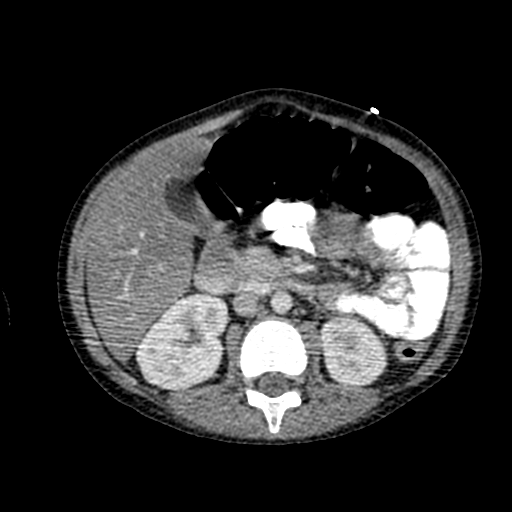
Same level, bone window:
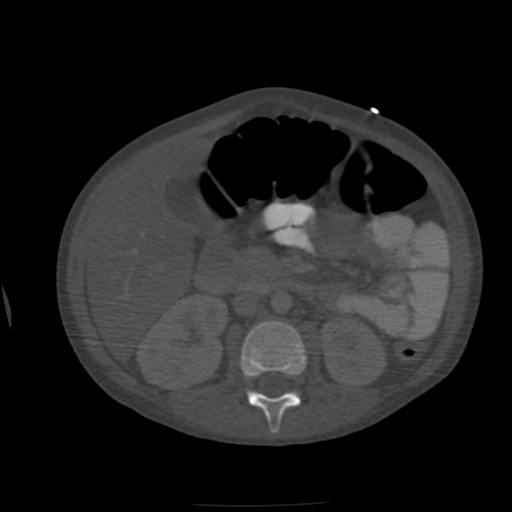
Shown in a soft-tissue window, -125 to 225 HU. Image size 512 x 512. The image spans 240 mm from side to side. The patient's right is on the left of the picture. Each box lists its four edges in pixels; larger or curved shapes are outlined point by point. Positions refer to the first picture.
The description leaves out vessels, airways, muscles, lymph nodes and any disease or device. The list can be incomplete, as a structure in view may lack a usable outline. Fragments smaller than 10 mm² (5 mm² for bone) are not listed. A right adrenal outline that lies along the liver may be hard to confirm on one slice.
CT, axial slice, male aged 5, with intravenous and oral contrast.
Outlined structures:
[{"structure": "liver", "location": ["outline (189, 132) (200, 132) (207, 138) (209, 150) (203, 169) (193, 177) (169, 173) (161, 185) (166, 210) (193, 239) (191, 289) (151, 323) (124, 363) (111, 353) (104, 342) (88, 303) (85, 252) (90, 222) (103, 194) (122, 174) (157, 147)"]},
{"structure": "gallbladder", "location": ["outline (169, 175) (183, 178) (197, 191) (203, 203) (217, 222) (218, 230) (213, 235) (205, 236) (191, 230) (168, 209) (165, 200) (164, 187) (166, 178)"]},
{"structure": "pancreas", "location": ["left=245, top=244, right=283, bottom=274"]},
{"structure": "duodenum", "location": ["outline (222, 234) (227, 234) (232, 239) (246, 271) (269, 278) (303, 278) (310, 283) (311, 293) (306, 295) (297, 291) (265, 287) (242, 287) (230, 295) (200, 291) (194, 286) (194, 269) (198, 257) (207, 240)"]},
{"structure": "small intestine", "location": ["outline (275, 200) (320, 200) (362, 218) (373, 220) (397, 212) (415, 222) (425, 220) (439, 224) (447, 236) (450, 281) (437, 328) (423, 337) (408, 340) (359, 317) (328, 314) (318, 300) (321, 284) (337, 282) (373, 289) (380, 279) (378, 271) (361, 261) (314, 256) (258, 236) (254, 220)"]},
{"structure": "large intestine", "location": ["outline (268, 109) (295, 110) (321, 118) (363, 134) (400, 154) (424, 173) (443, 218) (419, 220) (403, 211) (366, 215) (328, 199) (312, 197) (271, 199) (241, 226) (221, 222) (197, 188) (210, 151) (218, 138) (236, 122)", "left=393, top=339, right=429, bottom=364"]},
{"structure": "right kidney", "location": ["outline (195, 294) (216, 296) (223, 301) (227, 310) (227, 319) (220, 335) (219, 369) (208, 379) (187, 387) (158, 387) (144, 375) (138, 363) (138, 347) (161, 315) (177, 302)"]},
{"structure": "left kidney", "location": ["outline (337, 318) (353, 319) (363, 323) (376, 334) (383, 344) (386, 354) (385, 362) (377, 376) (369, 383) (364, 385) (341, 383) (330, 375) (326, 367) (321, 331) (326, 322)"]},
{"structure": "bones", "location": ["outline (269, 320) (284, 322) (300, 336) (305, 350) (306, 363) (298, 374) (290, 375) (279, 370) (269, 370) (255, 376) (247, 377) (244, 375) (240, 365) (240, 356) (246, 336) (255, 326)", "outline (247, 390) (262, 393) (269, 398) (276, 398) (286, 392) (294, 391) (299, 396) (301, 401) (299, 405) (288, 407) (284, 410) (278, 425) (278, 429) (277, 431) (273, 432) (270, 430) (270, 424) (263, 410) (254, 405) (251, 405) (248, 402) (246, 393)"]},
{"structure": "skin surface", "location": ["outline (264, 88) (301, 90) (366, 108) (417, 136) (442, 160) (461, 187) (473, 213) (481, 249) (481, 288) (471, 331) (459, 358) (444, 377) (366, 427) (329, 439) (283, 445) (232, 443) (199, 437) (155, 421) (115, 399) (95, 381) (77, 356) (62, 321) (57, 294) (58, 252) (67, 218) (83, 188) (113, 155) (171, 120) (237, 94)"]}]